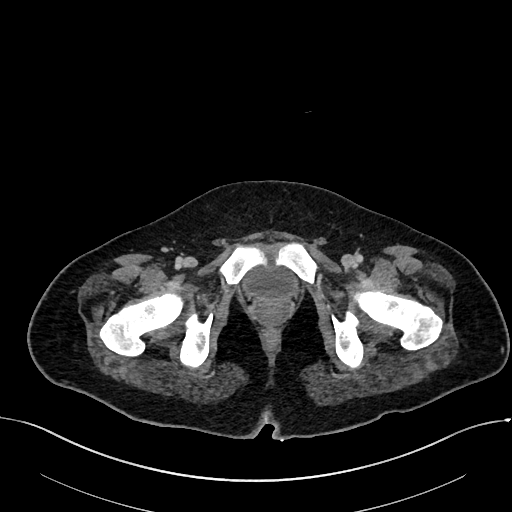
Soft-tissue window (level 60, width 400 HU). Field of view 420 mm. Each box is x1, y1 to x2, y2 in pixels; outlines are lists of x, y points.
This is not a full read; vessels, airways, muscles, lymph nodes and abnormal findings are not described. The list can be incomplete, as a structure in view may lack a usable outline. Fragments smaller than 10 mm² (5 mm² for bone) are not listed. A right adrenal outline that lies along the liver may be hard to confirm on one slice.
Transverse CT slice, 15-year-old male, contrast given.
Outlined structures:
Right proximal femur: outline [164, 293, 181, 297, 184, 300, 183, 310, 171, 324, 147, 331, 139, 337, 145, 343, 145, 350, 140, 355, 121, 355, 110, 350, 104, 344, 99, 331, 111, 315, 123, 307]; 20.7 cm²
Urinary bladder: x1=242 y1=265 x2=299 y2=298; 10.8 cm²
Prostate: x1=255 y1=299 x2=290 y2=326; 5.4 cm²
Rectum: x1=262 y1=328 x2=280 y2=343; 1.7 cm²
Left proximal femur: outline [370, 290, 415, 300, 428, 306, 442, 320, 438, 338, 420, 349, 405, 349, 400, 344, 400, 339, 404, 334, 403, 331, 375, 321, 356, 303, 356, 297, 360, 292]; 19.9 cm²
Other bones: x1=180 y1=314 x2=211 y2=367; outline [240, 247, 255, 248, 262, 254, 264, 261, 262, 263, 258, 263, 252, 266, 238, 282, 229, 283, 227, 282, 222, 273, 221, 267, 233, 252]; x1=277 y1=244 x2=315 y2=283; x1=332 y1=312 x2=363 y2=367
Skin surface: outline [248, 180, 282, 180, 323, 188, 454, 248, 475, 267, 499, 305, 510, 331, 510, 356, 505, 364, 491, 376, 416, 409, 388, 413, 339, 433, 290, 439, 280, 439, 269, 429, 247, 439, 232, 439, 193, 429, 142, 423, 83, 393, 57, 385, 40, 372, 28, 348, 28, 327, 42, 295, 65, 266, 209, 190]